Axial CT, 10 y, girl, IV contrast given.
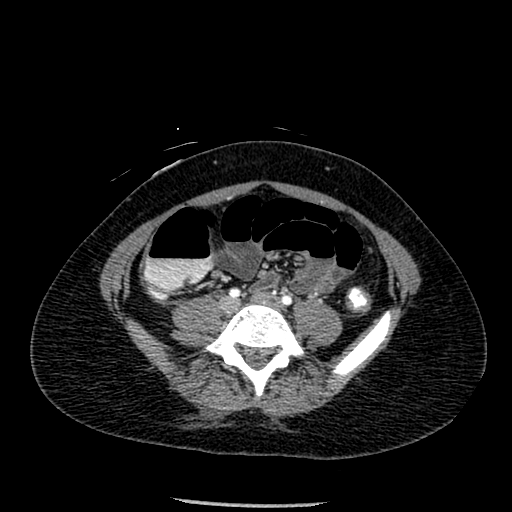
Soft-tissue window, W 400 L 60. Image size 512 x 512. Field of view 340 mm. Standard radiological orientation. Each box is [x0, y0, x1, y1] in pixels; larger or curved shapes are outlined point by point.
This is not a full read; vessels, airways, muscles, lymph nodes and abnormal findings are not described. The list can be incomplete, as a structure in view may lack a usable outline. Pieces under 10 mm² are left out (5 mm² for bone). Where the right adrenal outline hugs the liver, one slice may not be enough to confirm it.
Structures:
Large intestine at outline 185,206 199,206 212,216 211,268 197,283 163,301 155,301 148,297 141,286 140,260 156,228 173,212; [344, 281, 371, 314]. Small intestine: outline 247,194 265,199 293,197 334,210 363,236 359,264 331,292 301,294 288,288 295,269 306,261 299,252 278,250 267,253 248,281 216,267 214,252 223,245 220,237 222,214 232,200; outline 270,272 275,272 279,276 279,281 275,285 253,293 248,292 248,288 253,283. Bones: outline 250,305 261,305 278,312 302,350 299,354 290,353 287,365 277,367 271,372 265,381 261,395 256,393 254,383 240,368 227,364 219,353 207,348 218,338 232,318 with a hole 235,342 255,347 270,347 279,344 283,349 262,369 254,370 235,350 233,347; outline 386,313 389,314 388,329 387,333 378,346 370,355 348,372 343,374 336,372 336,366 375,327. Skin surface: outline 246,140 301,142 362,164 384,180 413,209 454,260 481,315 487,358 472,391 442,428 404,447 352,459 326,461 275,455 217,455 101,433 64,414 43,394 30,362 32,328 44,295 70,255 122,200 164,166 203,150.